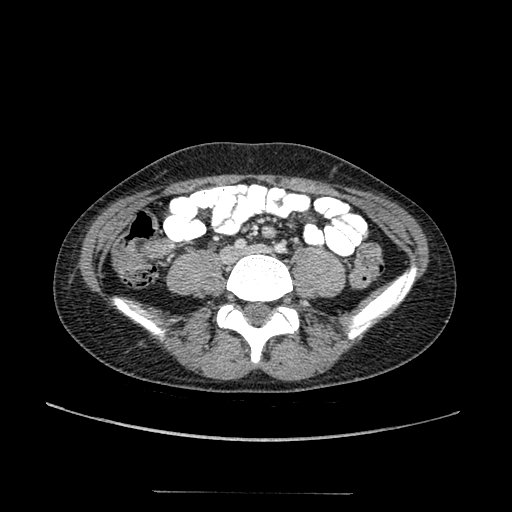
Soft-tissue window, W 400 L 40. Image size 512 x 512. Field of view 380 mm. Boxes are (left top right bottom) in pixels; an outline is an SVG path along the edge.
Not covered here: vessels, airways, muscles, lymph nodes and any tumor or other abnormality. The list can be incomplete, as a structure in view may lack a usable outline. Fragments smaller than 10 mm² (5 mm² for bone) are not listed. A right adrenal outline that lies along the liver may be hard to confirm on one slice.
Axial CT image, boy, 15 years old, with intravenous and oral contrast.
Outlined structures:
| Label | Position |
|---|---|
| Large intestine | outline M144 207L153 213L159 225L157 231L149 239L146 249L147 253L155 260L159 272L156 280L151 285L132 288L119 277L110 260L109 253L137 211Z; outline M365 241H373L380 246L384 257V272L379 278L374 280L367 287L356 290L350 285L349 275L354 260L355 251L357 247Z |
| Small intestine | outline M231 184H257L312 198L330 196L339 199L352 213H359L365 218L368 234L350 254L342 256L323 245L306 244L302 240V224L311 220L323 225L327 221L323 215L291 212L281 220L269 213H255L246 219L234 236H227L215 231L214 211L205 207L195 214L205 227L200 237L180 242L174 251L160 259L150 253L151 240L163 232L162 221L171 197Z; outline M265 224L274 227L275 235L273 237H264L261 234L260 227Z |
| Skeleton | outline M116 299L121 300L132 311L138 313L152 322L162 332L161 334L153 332L126 314L116 305Z; outline M225 305H231L234 309L241 312L247 323L255 328L264 326L279 307L291 308L295 310L297 314L298 326L292 333L276 334L268 338L262 346L258 361L254 362L251 358V347L246 339L236 330L220 327L218 324V311Z; outline M255 254L275 258L287 268L292 281L291 291L276 299L251 301L238 297L227 289V280L234 266L245 256Z; outline M412 268L415 269V275L413 281L403 297L398 302L393 303L383 312L372 318L369 321L370 322L368 325L360 333L351 338L348 334L352 329L351 326L353 324V318L394 282L405 274H408Z |
| Outer skin contour | outline M212 142H285L316 148L361 168L420 207L443 236L455 271L453 307L435 340L414 358L389 371L357 381L291 393H212L148 383L111 369L80 346L63 325L54 301L56 261L68 232L99 198L140 169L178 150Z |